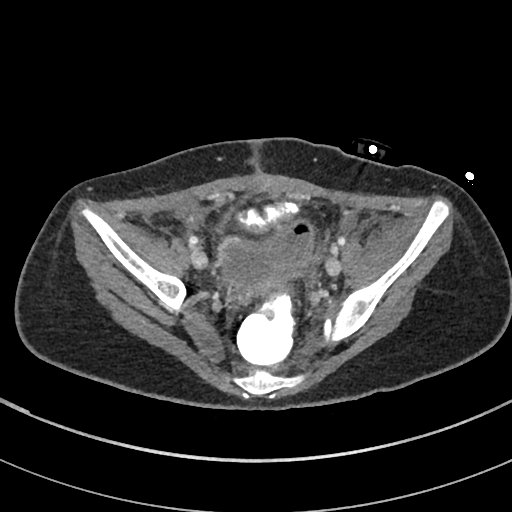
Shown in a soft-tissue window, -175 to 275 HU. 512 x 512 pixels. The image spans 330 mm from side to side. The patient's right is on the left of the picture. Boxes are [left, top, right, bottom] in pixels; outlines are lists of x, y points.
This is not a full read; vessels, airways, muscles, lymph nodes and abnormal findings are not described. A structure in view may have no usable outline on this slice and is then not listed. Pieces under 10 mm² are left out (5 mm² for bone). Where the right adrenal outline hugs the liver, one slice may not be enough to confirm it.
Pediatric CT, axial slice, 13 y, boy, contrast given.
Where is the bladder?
Outline 295,220 308,222 314,232 311,256 298,275 258,292 239,289 225,279 218,253 220,242 224,238 238,236 259,242.
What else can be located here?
Small bowel: [234, 202, 298, 234]
Rectum: outline 282,284 288,284 292,288 294,332 291,348 283,359 275,363 265,365 252,363 241,354 238,348 236,342 238,329 270,292
Bone: outline 85,210 101,218 148,265 159,272 176,277 183,284 185,295 181,305 177,309 168,307 112,253 84,214; outline 259,372 264,372 279,378 299,377 301,379 292,386 283,386 266,393 251,393 236,382 236,379 238,378 247,378; outline 436,202 441,202 447,207 446,216 413,261 387,287 365,322 355,331 340,339 327,336 324,330 325,323 329,321 333,327 346,299 357,290 378,280 400,260
Body surface (skin): outline 269,137 294,137 325,144 391,167 419,167 461,187 486,217 510,260 510,326 482,354 439,375 354,401 283,411 204,409 137,395 60,369 39,358 25,345 14,317 20,273 44,222 70,189 86,180 140,166 189,148